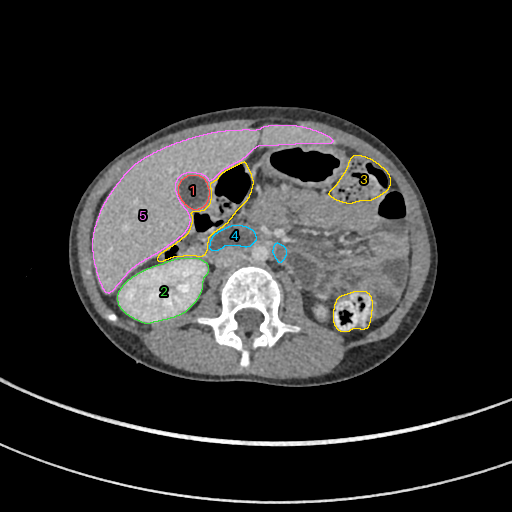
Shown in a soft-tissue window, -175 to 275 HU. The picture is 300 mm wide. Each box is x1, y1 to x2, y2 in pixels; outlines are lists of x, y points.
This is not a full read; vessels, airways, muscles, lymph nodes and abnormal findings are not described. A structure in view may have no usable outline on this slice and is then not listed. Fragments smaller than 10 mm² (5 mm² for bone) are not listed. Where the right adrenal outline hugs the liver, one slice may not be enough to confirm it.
Axial CT image, 9 y, female, with contrast.
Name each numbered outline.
1: gallbladder
2: right kidney
3: large intestine
4: duodenum
5: liver
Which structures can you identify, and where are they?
Liver: outline [268, 125, 302, 126, 321, 132, 333, 141, 259, 145, 209, 181, 200, 173, 182, 174, 175, 183, 175, 190, 189, 214, 187, 229, 176, 240, 133, 267, 112, 291, 105, 292, 94, 264, 92, 238, 100, 210, 123, 175, 144, 157, 176, 142, 211, 132, 255, 130]
Right kidney: outline [177, 258, 199, 258, 208, 265, 201, 292, 185, 312, 167, 319, 144, 323, 129, 316, 120, 308, 117, 294, 128, 279, 147, 268]
Large intestine: outline [244, 161, 253, 180, 249, 197, 228, 222, 208, 238, 205, 254, 202, 256, 174, 256, 158, 261, 157, 257, 161, 252, 188, 232, 192, 222, 190, 213, 203, 210, 209, 204, 210, 183, 225, 170]; outline [353, 155, 361, 155, 370, 158, 387, 171, 390, 177, 390, 185, 385, 192, 371, 200, 360, 200, 352, 203, 336, 200, 328, 194, 345, 171]; outline [353, 291, 366, 291, 371, 296, 372, 310, 370, 322, 368, 327, 364, 329, 353, 328, 349, 331, 340, 331, 336, 328, 333, 322, 334, 304, 339, 296]
Gallbladder: outline [187, 175, 199, 175, 203, 177, 207, 182, 209, 196, 206, 204, 201, 208, 192, 209, 188, 207, 184, 204, 178, 194, 178, 185, 181, 179]
Duodenum: outline [231, 225, 242, 225, 252, 229, 255, 233, 256, 240, 250, 246, 246, 247, 239, 245, 225, 245, 218, 250, 211, 250, 209, 248, 209, 245, 212, 236, 218, 231]; x1=272 y1=242 x2=286 y2=262
Small intestine: outline [269, 186, 304, 188, 345, 205, 372, 202, 399, 189, 407, 204, 409, 273, 396, 306, 389, 313, 375, 317, 374, 297, 368, 289, 356, 288, 323, 295, 301, 287, 286, 265, 290, 246, 341, 257, 366, 252, 369, 243, 362, 233, 342, 228, 252, 221, 248, 210, 255, 198]
Stomach: outline [298, 145, 323, 145, 342, 150, 345, 155, 343, 170, 335, 179, 322, 186, 302, 185, 264, 171, 261, 159, 266, 150]
Left kidney: x1=314 y1=302 x2=328 y2=321
Bones: outline [252, 266, 266, 271, 277, 284, 280, 294, 277, 307, 279, 320, 284, 324, 297, 326, 299, 330, 285, 331, 271, 346, 254, 347, 255, 339, 263, 333, 259, 328, 264, 321, 264, 315, 255, 307, 242, 307, 234, 314, 237, 327, 233, 332, 241, 340, 241, 348, 237, 349, 220, 344, 216, 340, 213, 327, 207, 323, 201, 323, 198, 319, 219, 317, 222, 312, 222, 290, 229, 277, 240, 268]; x1=240 y1=351 x2=248 y2=365
Skin surface: outline [246, 106, 308, 108, 359, 126, 383, 143, 400, 161, 423, 199, 437, 250, 435, 282, 429, 302, 406, 340, 385, 360, 364, 373, 333, 383, 301, 387, 177, 377, 152, 369, 127, 355, 97, 326, 78, 295, 69, 265, 69, 235, 78, 203, 94, 178, 122, 152, 170, 124, 199, 114]